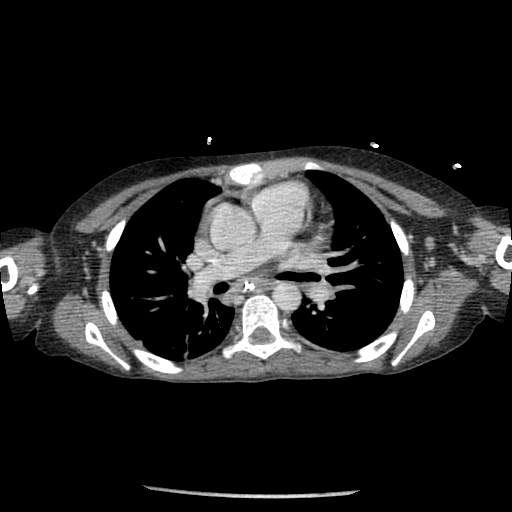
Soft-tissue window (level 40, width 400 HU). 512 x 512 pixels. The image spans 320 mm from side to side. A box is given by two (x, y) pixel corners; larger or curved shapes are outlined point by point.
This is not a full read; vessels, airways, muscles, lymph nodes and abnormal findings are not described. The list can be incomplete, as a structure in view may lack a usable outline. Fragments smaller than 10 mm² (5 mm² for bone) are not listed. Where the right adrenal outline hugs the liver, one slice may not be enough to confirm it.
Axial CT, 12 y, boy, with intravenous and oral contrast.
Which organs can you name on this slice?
Vertebral canal, right lung, left lung, heart and esophagus.
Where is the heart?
Outline (286, 176) (312, 183) (329, 205) (332, 225) (322, 249) (304, 263) (272, 273) (225, 277) (209, 270) (195, 250) (198, 225) (206, 202) (217, 195) (252, 190); area 41.8 cm².
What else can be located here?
- Vertebral canal: outline (259, 326) (265, 327) (271, 334) (271, 338) (266, 344) (258, 344) (253, 342) (251, 339) (252, 332)
- Right lung: outline (185, 178) (204, 180) (219, 189) (201, 208) (192, 249) (183, 260) (176, 258) (186, 277) (187, 298) (203, 307) (204, 319) (208, 316) (211, 299) (232, 308) (233, 317) (225, 336) (214, 347) (194, 357) (189, 356) (186, 349) (180, 359) (170, 359) (151, 351) (141, 339) (130, 333) (120, 319) (110, 290) (110, 266) (114, 250) (134, 214) (165, 187) with a hole (159, 236) (166, 248) (164, 252) (157, 242); area 52.2 cm²
- Left lung: outline (311, 170) (333, 174) (364, 195) (381, 213) (401, 258) (403, 280) (395, 313) (376, 337) (355, 349) (344, 351) (319, 345) (305, 337) (292, 320) (292, 315) (300, 307) (310, 310) (314, 316) (326, 309) (326, 303) (333, 300) (337, 292) (353, 290) (355, 285) (333, 285) (328, 277) (363, 265) (358, 258) (344, 265) (329, 263) (331, 258) (345, 255) (353, 246) (332, 247) (336, 224) (334, 208) (307, 175); area 41.2 cm²
- Esophagus: outline (251, 276) (259, 276) (268, 280) (270, 282) (270, 286) (264, 290) (257, 292) (237, 293) (234, 291) (233, 284) (235, 282); area 2.0 cm²
- Bone: outline (4, 257) (10, 257) (13, 260) (17, 269) (16, 282) (8, 290) (3, 290) (2, 288) (3, 283) (7, 283) (9, 281) (8, 267) (6, 265) (1, 266) (1, 259); outline (89, 322) (92, 323) (98, 329) (103, 342) (111, 353) (123, 361) (129, 367) (127, 369) (101, 346) (90, 343) (86, 339) (85, 327); outline (105, 291) (108, 293) (115, 310) (116, 318) (114, 323) (111, 323) (107, 318) (102, 305) (102, 295); outline (122, 221) (124, 224) (119, 238) (114, 246) (109, 250) (106, 247) (108, 236) (111, 231); outline (136, 350) (144, 351) (167, 360) (174, 367) (178, 368) (179, 371) (174, 373) (168, 373) (154, 369) (140, 360) (136, 355); outline (255, 296) (265, 296) (275, 306) (279, 335) (294, 347) (281, 347) (265, 358) (242, 349) (232, 352) (227, 357) (224, 354) (224, 351) (231, 349) (244, 336) (242, 311) (246, 302) with a hole (258, 325) (266, 327) (276, 339) (270, 344) (252, 345) (248, 341) (248, 336); outline (249, 164) (255, 164) (260, 168) (259, 171) (252, 174) (249, 183) (240, 183) (231, 177) (230, 172) (233, 169); (306, 162)-(317, 168); outline (392, 333) (395, 334) (393, 341) (381, 354) (367, 361) (357, 361) (361, 357) (360, 350) (362, 348); outline (392, 222) (399, 227) (405, 237) (408, 246) (407, 253) (405, 253) (400, 248) (396, 240) (392, 230); outline (426, 311) (432, 313) (434, 317) (434, 326) (431, 329) (422, 333) (394, 365) (392, 363) (393, 361) (410, 342) (417, 329) (420, 318); outline (407, 280) (410, 280) (413, 285) (413, 296) (411, 304) (407, 311) (405, 312) (401, 308) (400, 299) (404, 283); outline (506, 235) (509, 237) (510, 243) (505, 248) (503, 253) (503, 259) (506, 262) (510, 262) (509, 269) (501, 266) (498, 263) (495, 255) (501, 239)
- Body surface (skin): outline (317, 145) (376, 150) (425, 172) (473, 202) (504, 210) (510, 217) (511, 282) (510, 298) (502, 314) (482, 322) (463, 343) (448, 353) (398, 373) (363, 373) (330, 379) (272, 379) (250, 383) (177, 383) (119, 377) (65, 357) (50, 355) (13, 331) (1, 298) (1, 233) (18, 227) (50, 227) (97, 183) (140, 162)